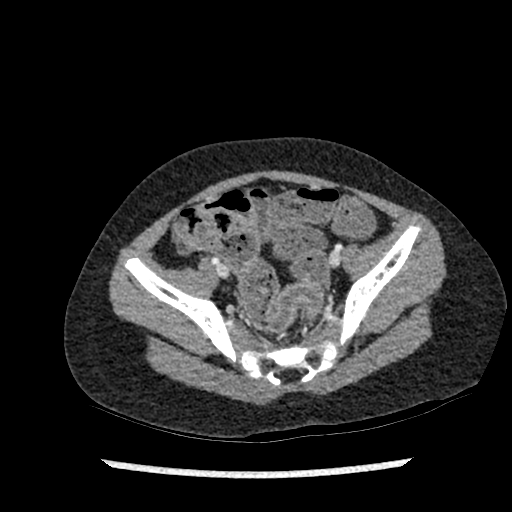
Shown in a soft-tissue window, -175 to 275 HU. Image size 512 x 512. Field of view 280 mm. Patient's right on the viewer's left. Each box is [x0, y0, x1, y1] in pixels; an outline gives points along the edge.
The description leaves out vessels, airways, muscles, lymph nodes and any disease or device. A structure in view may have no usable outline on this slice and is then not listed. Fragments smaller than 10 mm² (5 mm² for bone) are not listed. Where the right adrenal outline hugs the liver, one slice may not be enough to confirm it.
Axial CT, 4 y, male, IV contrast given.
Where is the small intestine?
Outline 245,185 261,185 269,193 264,222 269,237 259,246 257,255 248,259 234,274 214,253 194,251 174,228 173,220 184,206.
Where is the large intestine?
Outline 172,228 191,249 191,254 188,257 180,257 174,250 170,241 170,232; outline 297,186 312,190 332,187 361,199 372,210 376,228 369,238 358,242 334,235 330,221 318,229 327,237 325,253 329,265 329,289 323,289 323,305 310,321 300,318 302,310 299,308 290,326 275,333 257,327 248,317 239,295 238,275 247,262 259,256 273,268 282,288 300,281 289,271 288,261 278,261 272,255 272,239 266,229 272,198.
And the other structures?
Bones: outline 136,257 158,277 176,289 193,297 206,299 216,307 223,321 231,323 226,325 226,329 236,355 234,361 219,350 189,316 160,300 138,281 125,266 125,263 130,258; [241, 352, 261, 377]; outline 329,342 335,347 336,351 335,356 331,360 331,366 324,370 318,371 311,379 307,381 302,381 302,378 309,372 307,367 298,363 294,365 280,365 272,358 266,355 269,352 293,347 306,348 308,350 302,360 308,366 316,370 322,363 323,353 326,349 324,346; [266, 372, 279, 385]; outline 410,226 416,226 420,229 403,265 371,301 355,331 341,343 345,302 351,287 384,257
Skin surface: outline 286,136 340,143 381,161 443,204 485,250 501,280 506,303 493,349 478,379 451,397 383,417 232,439 156,429 125,419 93,401 81,389 68,365 64,323 80,271 110,217 146,176 188,150 222,141